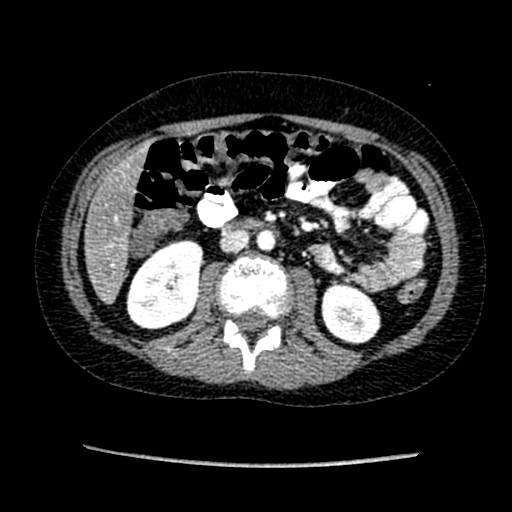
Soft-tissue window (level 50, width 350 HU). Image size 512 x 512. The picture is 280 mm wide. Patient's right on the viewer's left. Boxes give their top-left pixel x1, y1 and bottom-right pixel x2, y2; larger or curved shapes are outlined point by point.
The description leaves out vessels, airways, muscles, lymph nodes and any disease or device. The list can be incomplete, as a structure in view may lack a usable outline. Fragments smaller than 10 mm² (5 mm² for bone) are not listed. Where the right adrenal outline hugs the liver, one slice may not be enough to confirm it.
Pediatric CT, axial slice, 10 y, boy, IV contrast given.
Outlined structures:
- Liver: outline [144, 146, 147, 146, 147, 150, 134, 192, 123, 277, 115, 298, 107, 305, 96, 293, 86, 267, 84, 232, 88, 210, 105, 177, 122, 160]
- Right kidney: outline [181, 241, 194, 242, 201, 248, 198, 290, 192, 309, 183, 318, 163, 327, 136, 324, 127, 308, 128, 293, 134, 276, 154, 253]
- Large intestine: outline [248, 129, 306, 130, 327, 134, 333, 137, 334, 142, 318, 153, 294, 162, 284, 172, 259, 160, 237, 169, 216, 169, 190, 207, 188, 220, 164, 236, 147, 255, 133, 257, 130, 243, 134, 205, 150, 146, 168, 137, 183, 140, 208, 132]; x1=359 y1=143 x2=392 y2=169; x1=396 y1=278 x2=426 y2=303
- Small intestine: outline [334, 146, 354, 149, 367, 168, 398, 176, 417, 205, 428, 212, 425, 269, 421, 273, 378, 293, 329, 273, 316, 264, 308, 249, 310, 246, 329, 243, 337, 261, 355, 272, 362, 265, 388, 257, 386, 241, 392, 234, 365, 219, 349, 220, 350, 226, 338, 233, 333, 219, 317, 208, 290, 198, 266, 203, 257, 190, 233, 194, 231, 197, 239, 213, 220, 226, 209, 227, 200, 220, 197, 205, 207, 185, 230, 179, 238, 170, 253, 163, 268, 164, 280, 175, 285, 175, 295, 164, 304, 164]
- Duodenum: outline [240, 218, 251, 218, 270, 223, 278, 230, 279, 233, 276, 234, 271, 229, 257, 230, 249, 227, 239, 227, 229, 232, 225, 232, 222, 229, 222, 227, 228, 222]
- Left kidney: outline [336, 284, 346, 284, 357, 288, 374, 304, 379, 316, 379, 328, 367, 341, 351, 343, 337, 337, 327, 328, 321, 311, 322, 298, 326, 290]
- Skeleton: outline [237, 261, 252, 265, 269, 262, 281, 268, 285, 276, 283, 294, 279, 298, 274, 294, 264, 300, 265, 305, 277, 306, 275, 315, 269, 315, 262, 306, 249, 307, 239, 313, 229, 311, 229, 304, 225, 301, 223, 302, 224, 298, 221, 295, 220, 286, 228, 268]; outline [228, 321, 235, 324, 238, 329, 236, 332, 245, 340, 247, 348, 251, 354, 255, 352, 254, 351, 258, 341, 265, 337, 268, 334, 268, 331, 273, 327, 277, 327, 279, 329, 279, 344, 271, 350, 262, 350, 255, 355, 255, 366, 251, 370, 247, 370, 242, 367, 243, 363, 241, 350, 238, 347, 231, 347, 227, 342, 224, 341, 225, 326]
- Outer skin contour: outline [238, 70, 319, 76, 374, 92, 424, 124, 457, 166, 475, 201, 483, 229, 485, 293, 479, 322, 468, 345, 450, 367, 423, 387, 370, 403, 334, 407, 287, 407, 249, 399, 161, 397, 117, 387, 94, 377, 76, 364, 51, 334, 38, 300, 34, 246, 44, 201, 63, 165, 90, 134, 136, 100, 189, 77]